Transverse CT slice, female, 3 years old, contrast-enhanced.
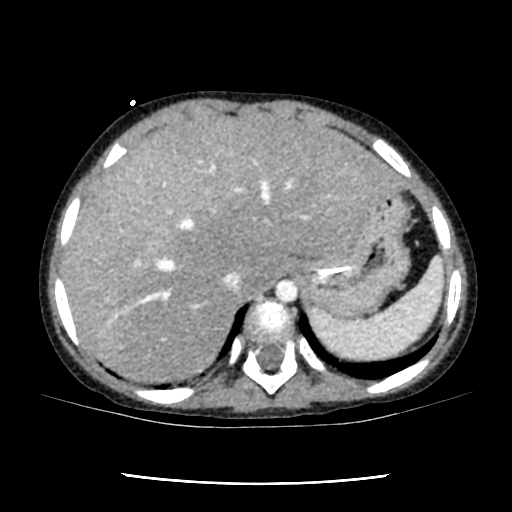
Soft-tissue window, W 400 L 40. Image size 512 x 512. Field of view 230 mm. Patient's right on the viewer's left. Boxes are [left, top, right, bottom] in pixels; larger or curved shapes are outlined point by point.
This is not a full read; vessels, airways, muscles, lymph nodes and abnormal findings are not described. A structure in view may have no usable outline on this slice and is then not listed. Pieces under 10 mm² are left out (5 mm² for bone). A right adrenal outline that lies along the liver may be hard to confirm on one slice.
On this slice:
[{"structure": "liver", "location": ["outline 230,118 335,130 387,165 400,182 391,191 365,205 352,235 337,252 298,261 265,290 246,295 240,275 233,269 225,270 220,283 239,302 219,351 204,369 171,382 150,383 130,379 96,360 80,340 63,282 66,246 92,188 109,168 144,138 177,122"]},
{"structure": "right lung", "location": ["[234, 311, 242, 331]"]},
{"structure": "spinal canal", "location": ["[257, 344, 283, 369]"]},
{"structure": "stomach", "location": ["outline 396,190 410,204 402,235 412,260 409,273 386,295 376,311 364,317 336,317 318,305 306,304 294,277 296,265 339,252 355,233 367,205"]},
{"structure": "left lung", "location": ["[301, 320, 311, 340]", "outline 424,348 424,352 415,360 403,366 400,369 392,371 386,375 367,377 364,376 359,369 362,366 367,366 371,364 383,364 386,362 394,362 397,360 401,360 403,358 407,358 419,352"]},
{"structure": "spleen", "location": ["outline 437,252 444,269 441,303 427,330 409,347 387,357 355,360 330,350 317,337 308,317 309,306 316,306 343,320 357,321 374,316 416,285"]},
{"structure": "bones", "location": ["outline 57,280 59,280 64,287 68,305 70,308 72,322 75,329 77,343 75,343 68,334 57,309 55,300 55,285", "[60, 198, 79, 244]", "[104, 144, 126, 167]", "outline 176,388 186,388 191,390 192,392 186,398 172,403 155,402 142,397 137,393 139,391 171,390", "[230, 339, 240, 362]", "outline 289,341 293,344 294,359 296,363 295,371 272,393 269,393 261,384 252,379 244,371 243,366 249,353 252,352 255,355 254,356 259,366 259,371 261,373 268,376 278,374 282,370 280,366 284,359 287,342", "outline 266,302 273,302 281,305 282,309 284,310 287,316 278,331 270,331 259,323 260,315 257,311 257,308 258,306", "[300, 338, 323, 369]", "outline 424,360 427,361 425,366 416,375 406,382 383,392 370,392 368,390 373,385 378,384 390,376", "outline 377,140 381,140 389,146 402,159 409,170 408,176 398,171 378,153 373,146", "[432, 207, 450, 248]", "outline 455,271 459,273 461,280 460,298 453,318 449,322 447,319 447,298 449,292 449,281 452,274"]},
{"structure": "skin surface", "location": ["outline 194,91 287,93 339,103 385,124 431,170 463,224 473,254 477,282 475,314 468,337 455,360 439,378 418,393 392,402 318,416 244,421 180,417 129,409 94,392 69,371 50,341 39,296 40,257 55,204 83,155 119,116 142,102"]}]